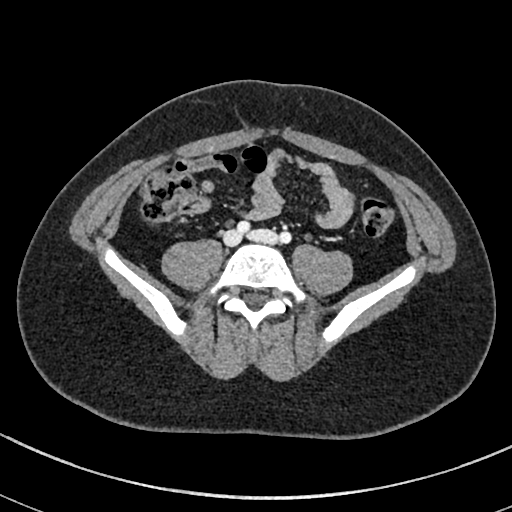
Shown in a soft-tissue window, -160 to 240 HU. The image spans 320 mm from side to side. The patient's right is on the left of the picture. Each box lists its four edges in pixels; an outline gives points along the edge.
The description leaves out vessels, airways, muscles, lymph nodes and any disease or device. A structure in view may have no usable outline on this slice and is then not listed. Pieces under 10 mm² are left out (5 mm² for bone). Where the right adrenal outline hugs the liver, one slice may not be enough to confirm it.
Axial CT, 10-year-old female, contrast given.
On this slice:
| Label | Position |
|---|---|
| Small intestine | left=174, top=152, right=239, bottom=174; left=177, top=195, right=211, bottom=215; outline (250, 144) (259, 144) (268, 153) (279, 146) (310, 163) (328, 164) (341, 185) (357, 199) (352, 216) (337, 229) (321, 228) (314, 220) (314, 216) (319, 212) (328, 211) (330, 202) (320, 177) (283, 157) (272, 179) (276, 190) (285, 201) (281, 212) (258, 221) (250, 221) (238, 215) (239, 210) (248, 211) (254, 206) (250, 196) (254, 191) (251, 185) (255, 174) (243, 164) (238, 153) |
| Large intestine | outline (162, 165) (168, 165) (179, 173) (189, 173) (197, 184) (197, 192) (194, 197) (184, 201) (179, 206) (176, 214) (170, 221) (155, 224) (141, 217) (138, 209) (137, 190) (143, 178) (149, 172); left=360, top=196, right=395, bottom=238 |
| Skeleton | outline (109, 249) (126, 267) (161, 292) (167, 298) (178, 318) (185, 324) (182, 333) (175, 334) (172, 332) (166, 326) (151, 302) (123, 275) (107, 263) (105, 260) (105, 255); outline (248, 245) (262, 246) (277, 251) (285, 262) (293, 282) (303, 293) (304, 297) (299, 300) (293, 292) (281, 290) (276, 286) (254, 287) (242, 284) (222, 285) (212, 292) (211, 290) (219, 281) (231, 257) (240, 248); left=221, top=296, right=226, bottom=300; outline (232, 298) (237, 298) (241, 300) (246, 307) (253, 312) (259, 311) (269, 301) (277, 299) (283, 301) (285, 298) (289, 300) (291, 305) (285, 302) (285, 309) (283, 312) (269, 313) (264, 316) (254, 328) (241, 312) (228, 310) (224, 307) (225, 303); outline (410, 266) (415, 271) (414, 276) (410, 282) (390, 291) (366, 308) (338, 337) (331, 341) (326, 340) (323, 336) (324, 331) (347, 304) (384, 286) |
| Outer skin contour | outline (234, 80) (320, 86) (367, 104) (393, 122) (426, 153) (467, 208) (491, 269) (495, 294) (493, 336) (485, 359) (468, 387) (429, 417) (395, 431) (357, 439) (147, 431) (108, 421) (69, 401) (45, 381) (32, 363) (20, 333) (16, 291) (28, 246) (53, 200) (100, 151) (156, 107) (186, 92) |